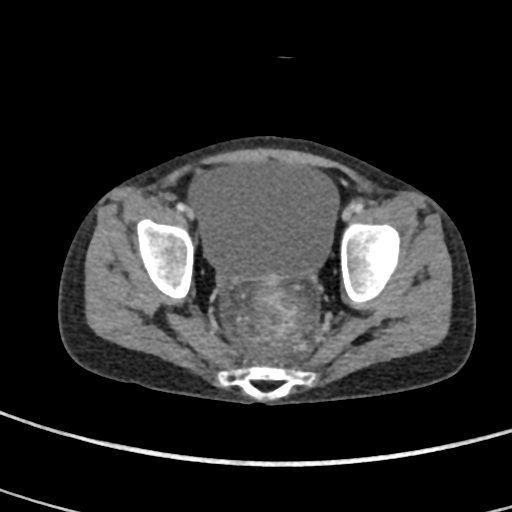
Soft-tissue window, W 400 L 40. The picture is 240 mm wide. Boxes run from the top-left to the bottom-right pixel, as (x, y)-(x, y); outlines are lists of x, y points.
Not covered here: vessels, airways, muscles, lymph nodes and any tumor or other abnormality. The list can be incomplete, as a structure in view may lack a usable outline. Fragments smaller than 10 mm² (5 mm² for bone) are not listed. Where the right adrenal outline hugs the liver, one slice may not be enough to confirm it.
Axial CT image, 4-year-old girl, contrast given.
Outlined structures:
Urinary bladder: outline (254, 161) (308, 165) (325, 173) (336, 185) (339, 205) (331, 243) (323, 263) (315, 271) (235, 277) (221, 273) (206, 255) (199, 223) (189, 199) (192, 180) (198, 174) (215, 168)
Rectum: outline (273, 286) (290, 288) (300, 296) (303, 303) (303, 317) (299, 331) (293, 337) (280, 341) (268, 341) (259, 337) (248, 326) (244, 315) (246, 299)
Uterus and cervix: (255, 276)-(287, 285)
Bones: outline (145, 219) (155, 224) (180, 228) (187, 234) (191, 242) (190, 284) (186, 294) (180, 298) (164, 293) (154, 283) (144, 264) (138, 238) (138, 224); outline (253, 367) (276, 369) (294, 368) (301, 372) (313, 372) (316, 375) (316, 378) (312, 383) (307, 381) (303, 383) (295, 383) (290, 387) (286, 394) (272, 398) (251, 395) (239, 384) (233, 383) (223, 385) (220, 382) (219, 374) (227, 369) with a hole (262, 379) (283, 380) (285, 382) (274, 390) (262, 392) (251, 384) (252, 381); outline (354, 224) (387, 225) (395, 230) (399, 239) (397, 261) (392, 272) (380, 291) (364, 301) (354, 301) (348, 295) (342, 272) (342, 243) (346, 231)
Skin surface: outline (254, 135) (301, 138) (331, 146) (406, 182) (444, 210) (465, 246) (476, 305) (473, 344) (467, 359) (455, 373) (437, 383) (400, 393) (275, 408) (231, 405) (156, 391) (100, 376) (71, 357) (58, 325) (59, 284) (72, 239) (93, 205) (121, 182) (174, 156) (222, 140)